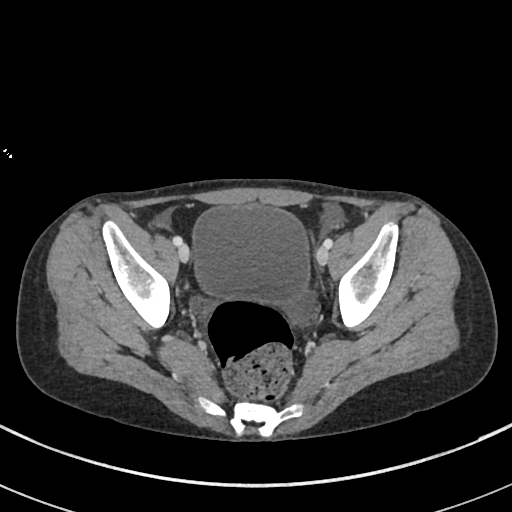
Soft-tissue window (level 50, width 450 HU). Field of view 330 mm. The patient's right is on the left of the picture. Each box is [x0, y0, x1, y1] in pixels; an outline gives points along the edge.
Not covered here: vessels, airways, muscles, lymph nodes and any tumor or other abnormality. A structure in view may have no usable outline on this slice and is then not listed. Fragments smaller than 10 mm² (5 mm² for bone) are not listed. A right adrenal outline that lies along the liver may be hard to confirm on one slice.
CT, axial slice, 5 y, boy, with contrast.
On this slice:
Urinary bladder: outline 250,204 284,210 296,217 305,230 309,280 303,294 294,301 276,303 220,297 205,292 198,283 192,241 198,218 216,206
Rectum: outline 231,299 272,306 282,313 293,330 291,377 285,391 274,400 241,398 224,385 207,337 206,323 218,304
Skeleton: outline 108,221 118,227 141,258 168,284 169,311 165,321 159,327 150,325 138,313 117,282 103,237 103,227; outline 202,397 206,398 210,402 218,406 224,412 224,414 219,415 209,413 200,402 200,398; outline 246,402 249,404 268,406 277,413 293,405 297,405 301,407 303,415 283,419 267,436 262,435 259,430 259,428 265,424 264,421 256,421 253,419 246,420 243,418 240,421 244,427 241,432 238,433 230,421 235,415 234,408 236,404; outline 390,222 397,226 398,235 389,283 368,316 357,325 349,327 342,319 339,306 340,280 371,247 382,227
Outer skin contour: outline 222,178 283,178 357,190 389,190 410,194 433,207 470,243 489,282 496,313 497,343 487,373 464,394 397,421 317,439 245,444 190,439 132,427 71,407 42,392 26,374 16,341 20,281 28,255 40,235 70,207 95,194 132,192